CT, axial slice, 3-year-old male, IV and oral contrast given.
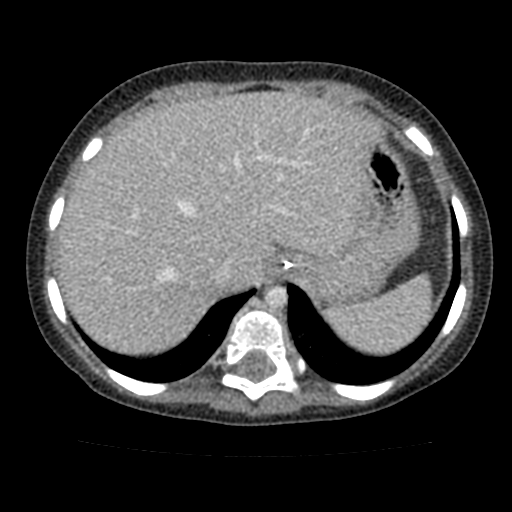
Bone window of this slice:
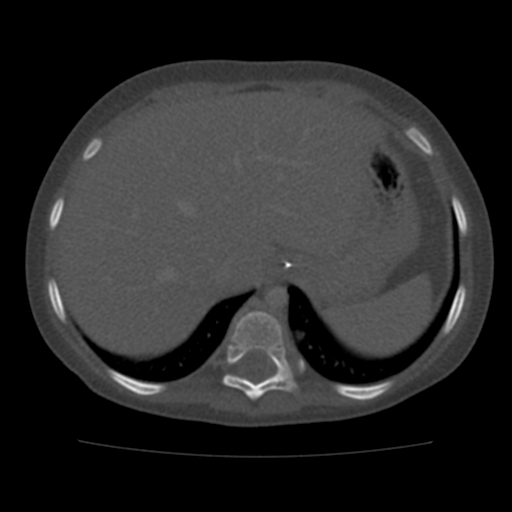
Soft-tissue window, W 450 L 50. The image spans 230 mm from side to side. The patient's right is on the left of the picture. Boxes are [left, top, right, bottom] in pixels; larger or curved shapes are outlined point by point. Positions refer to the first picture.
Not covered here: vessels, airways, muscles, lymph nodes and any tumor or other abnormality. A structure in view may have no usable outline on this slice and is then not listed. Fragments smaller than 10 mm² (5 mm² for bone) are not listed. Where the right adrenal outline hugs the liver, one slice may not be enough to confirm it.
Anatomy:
[{"structure": "liver", "location": ["outline 274,90 304,93 327,100 357,114 375,127 367,151 365,186 349,239 331,252 278,247 258,277 216,299 181,341 163,351 132,355 98,342 72,313 62,290 56,261 62,211 81,172 112,135 137,116 215,96"]},
{"structure": "right lung", "location": ["outline 240,295 245,295 246,298 231,317 219,344 197,368 182,377 165,381 134,377 111,366 98,351 99,349 134,361 147,361 160,357 185,342 215,305"]},
{"structure": "spinal canal", "location": ["[242, 353, 270, 380]"]},
{"structure": "esophagus", "location": ["[274, 253, 297, 276]"]},
{"structure": "left lung", "location": ["outline 291,288 297,289 306,298 343,356 365,361 393,358 419,342 432,326 436,327 429,332 431,337 420,353 402,369 371,381 347,382 332,379 315,369 300,349 299,344 305,333 293,329 290,325"]},
{"structure": "stomach", "location": ["outline 380,133 409,176 420,220 419,243 390,271 376,294 325,307 302,275 294,253 333,254 352,239 367,185 368,154"]},
{"structure": "spleen", "location": ["outline 420,274 429,276 431,310 425,325 405,345 382,353 365,352 344,342 328,323 327,314 330,309 366,302"]},
{"structure": "bones", "location": ["[47, 279, 65, 321]", "[49, 197, 64, 229]", "[83, 138, 102, 160]", "outline 108,370 112,370 140,382 163,385 164,389 158,393 151,395 137,394 115,381 110,376", "outline 253,311 262,311 271,315 281,327 284,356 290,367 292,379 297,386 291,391 272,389 251,399 241,389 226,385 222,381 226,374 230,374 257,383 273,375 277,370 266,352 260,348 248,350 234,363 227,361 228,345 236,344 231,340 236,322 242,316", "[299, 360, 305, 372]", "outline 388,381 392,383 384,392 373,398 365,400 358,400 344,396 340,394 335,388 336,385 363,387 380,384", "[406, 127, 432, 155]", "[443, 285, 465, 333]", "[452, 196, 467, 235]"]},
{"structure": "skin surface", "location": ["outline 200,60 321,61 352,66 397,85 422,103 439,121 461,154 481,194 489,222 493,260 489,301 480,330 466,355 448,374 390,406 364,415 279,425 226,425 159,415 113,401 92,389 52,350 35,320 26,279 30,217 52,161 81,118 112,89 154,68"]}]